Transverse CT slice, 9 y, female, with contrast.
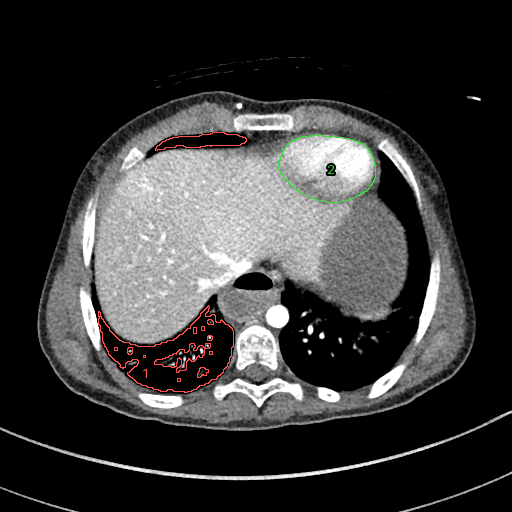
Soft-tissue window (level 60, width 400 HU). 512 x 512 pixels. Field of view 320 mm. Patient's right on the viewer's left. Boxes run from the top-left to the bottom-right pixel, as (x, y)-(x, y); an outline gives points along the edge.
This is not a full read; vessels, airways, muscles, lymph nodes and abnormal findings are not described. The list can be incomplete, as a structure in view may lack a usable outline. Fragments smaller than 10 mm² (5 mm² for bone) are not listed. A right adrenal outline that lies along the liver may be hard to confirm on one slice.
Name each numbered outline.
1: right lung
2: heart
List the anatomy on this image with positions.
Right breast: (93, 160)-(104, 175)
Liver: outline (176, 150) (238, 150) (267, 155) (273, 159) (281, 178) (298, 194) (323, 204) (348, 203) (350, 208) (323, 245) (318, 280) (295, 279) (272, 257) (242, 260) (235, 266) (231, 278) (215, 290) (179, 330) (164, 339) (141, 343) (120, 335) (102, 309) (95, 271) (98, 229) (106, 206) (121, 181) (150, 157); area 120.1 cm²
Right lung: outline (208, 305) (206, 316) (214, 314) (217, 322) (221, 319) (232, 328) (233, 346) (223, 372) (216, 379) (191, 391) (160, 391) (137, 383) (127, 372) (138, 361) (133, 359) (125, 367) (120, 367) (108, 354) (102, 341) (98, 311) (120, 340) (138, 346) (153, 346) (181, 334) with a hole (191, 343) (195, 346) (194, 350) (201, 345) (204, 353) (193, 361) (189, 358) (184, 370) (176, 371) (181, 365) (179, 357) (173, 367) (154, 363) (180, 349) (187, 352); outline (212, 132) (237, 134) (245, 137) (246, 141) (240, 145) (206, 145) (200, 147) (185, 147) (182, 145) (177, 145) (175, 147) (166, 147) (164, 149) (155, 150) (156, 146) (162, 141) (172, 137) (198, 136) (201, 134) (209, 134); area 26.2 cm²
Esophagus: (218, 269)-(276, 322); area 9.1 cm²
Vertebral canal: (246, 364)-(267, 380)
Heart: outline (310, 135) (349, 138) (365, 145) (375, 165) (375, 177) (369, 188) (351, 199) (327, 202) (311, 198) (291, 186) (278, 169) (280, 156) (289, 142); area 20.5 cm²
Left lung: outline (381, 155) (396, 168) (411, 193) (425, 250) (427, 283) (421, 309) (418, 315) (411, 313) (407, 317) (415, 323) (415, 331) (391, 366) (369, 383) (352, 389) (317, 385) (299, 377) (286, 362) (280, 348) (280, 333) (290, 321) (290, 309) (282, 302) (287, 283) (294, 288) (293, 294) (307, 305) (299, 318) (308, 317) (309, 320) (304, 329) (297, 331) (300, 334) (304, 332) (300, 338) (304, 344) (315, 332) (319, 340) (326, 337) (322, 323) (328, 330) (334, 328) (326, 317) (314, 312) (307, 298) (309, 294) (320, 300) (325, 308) (332, 308) (342, 318) (356, 320) (360, 324) (387, 322) (404, 307) (397, 300) (410, 273) (408, 230) (380, 194) with a hole (362, 328) (369, 334) (377, 334) (382, 341) (375, 346) (369, 339) (362, 339) (360, 344) (365, 354) (360, 358) (351, 348) (350, 339); area 40.9 cm²
Stomach: outline (370, 194) (376, 195) (401, 225) (405, 237) (406, 268) (394, 298) (382, 307) (362, 312) (327, 298) (320, 283) (323, 278) (322, 254) (329, 237) (352, 208); area 29.6 cm²
Left breast: (421, 171)-(438, 195)
Bone: outline (81, 290) (83, 290) (89, 296) (91, 305) (95, 313) (95, 318) (99, 331) (98, 348) (96, 348) (92, 342) (83, 320) (80, 302); (82, 210)-(95, 265); outline (133, 148) (136, 148) (143, 155) (139, 162) (135, 165) (123, 168) (122, 166) (125, 158); (139, 394)-(181, 408); outline (276, 378) (279, 378) (292, 384) (299, 385) (301, 389) (301, 398) (298, 399) (288, 391) (276, 391) (267, 396) (258, 406) (250, 396) (241, 391) (230, 391) (221, 398) (217, 398) (214, 394) (217, 386) (225, 386) (237, 379) (249, 384) (259, 386) (262, 384) (266, 384); (234, 114)-(293, 129); (237, 325)-(278, 369); (318, 388)-(339, 402); outline (400, 365) (404, 367) (396, 381) (380, 395) (370, 397) (369, 395) (376, 381); outline (384, 140) (405, 161) (409, 167) (417, 186) (419, 198) (412, 182) (402, 174) (400, 169) (396, 166) (391, 158) (379, 147) (379, 145); outline (436, 261) (439, 265) (439, 280) (437, 284) (437, 295) (435, 299) (434, 310) (423, 335) (417, 342) (416, 338) (420, 324) (420, 316) (424, 307) (426, 293) (430, 282) (432, 265)
Body surface (skin): outline (212, 90) (260, 100) (320, 98) (351, 104) (393, 122) (425, 151) (445, 188) (475, 310) (471, 349) (461, 366) (445, 382) (405, 405) (374, 415) (267, 431) (224, 432) (176, 427) (120, 415) (75, 393) (56, 374) (38, 338) (38, 307) (70, 196) (84, 166) (114, 131) (137, 115) (175, 98)